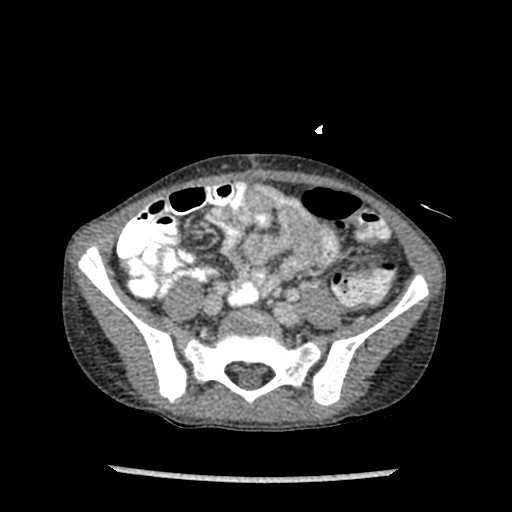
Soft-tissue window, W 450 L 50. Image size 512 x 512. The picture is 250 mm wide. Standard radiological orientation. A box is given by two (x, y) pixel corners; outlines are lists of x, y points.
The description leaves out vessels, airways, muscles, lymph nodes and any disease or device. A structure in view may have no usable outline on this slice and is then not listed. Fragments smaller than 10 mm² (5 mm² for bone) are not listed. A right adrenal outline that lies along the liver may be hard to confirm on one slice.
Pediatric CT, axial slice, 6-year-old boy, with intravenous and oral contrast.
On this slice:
The small bowel is at outline (167, 214) (178, 219) (185, 248) (214, 267) (217, 274) (207, 283) (202, 283) (193, 276) (178, 277) (161, 298) (141, 297) (129, 288) (123, 263) (146, 248) (150, 241) (152, 221) (158, 216); outline (239, 181) (267, 186) (296, 199) (311, 218) (328, 224) (336, 231) (338, 247) (334, 259) (327, 266) (304, 269) (291, 276) (273, 294) (237, 307) (232, 303) (232, 287) (237, 274) (222, 251) (221, 231) (205, 216) (211, 208) (226, 204) (234, 196); area 33.1 cm². Large bowel at outline (226, 182) (232, 182) (234, 188) (231, 197) (225, 203) (212, 204) (184, 214) (170, 211) (159, 213) (153, 216) (147, 225) (147, 242) (143, 248) (126, 257) (121, 257) (116, 252) (116, 242) (123, 228) (147, 205) (174, 190); outline (318, 185) (355, 194) (388, 223) (395, 241) (396, 265) (391, 289) (379, 304) (347, 308) (334, 298) (329, 284) (332, 271) (351, 266) (366, 253) (351, 235) (343, 233) (329, 221) (313, 216) (303, 205) (300, 195); area 22.1 cm². The bone is at outline (91, 247) (97, 248) (110, 285) (124, 306) (145, 324) (169, 336) (175, 358) (186, 375) (183, 393) (172, 402) (160, 393) (156, 369) (143, 334) (134, 322) (79, 267) (79, 261); outline (232, 336) (248, 339) (264, 336) (273, 338) (288, 351) (311, 342) (320, 354) (307, 369) (300, 385) (279, 385) (250, 402) (217, 380) (199, 380) (195, 376) (194, 364) (184, 351) (193, 339) (205, 347) (215, 348) (219, 342) with a hole (233, 360) (263, 362) (271, 366) (276, 375) (264, 386) (247, 391) (231, 382) (223, 372) (225, 365); outline (418, 275) (427, 284) (428, 293) (373, 331) (354, 350) (342, 380) (339, 398) (336, 401) (327, 405) (316, 401) (314, 398) (313, 379) (324, 366) (332, 344) (341, 339) (357, 336) (379, 323) (399, 303) (412, 281). Body surface (skin): outline (224, 154) (289, 154) (332, 166) (398, 208) (433, 243) (445, 269) (445, 295) (439, 331) (423, 374) (396, 403) (368, 415) (315, 429) (236, 431) (182, 427) (115, 401) (82, 370) (68, 343) (62, 317) (62, 274) (70, 239) (93, 218) (165, 176) (189, 164).